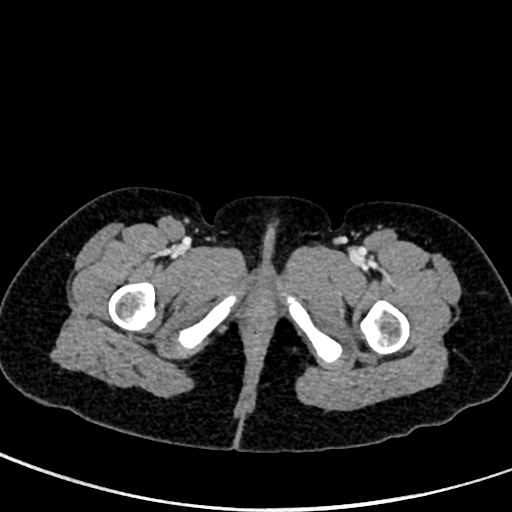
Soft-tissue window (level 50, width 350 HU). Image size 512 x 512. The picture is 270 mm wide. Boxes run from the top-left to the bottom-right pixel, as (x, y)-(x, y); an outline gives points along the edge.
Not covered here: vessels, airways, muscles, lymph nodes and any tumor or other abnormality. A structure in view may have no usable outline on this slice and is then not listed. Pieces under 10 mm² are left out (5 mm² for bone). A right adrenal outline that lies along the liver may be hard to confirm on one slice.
CT, axial slice, 4-year-old female, contrast given.
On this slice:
| Organ or tissue | Where |
|---|---|
| Right proximal femur | (108, 282)-(155, 330) |
| Rectum | (250, 323)-(262, 336) |
| Left proximal femur | (360, 300)-(410, 354) |
| Other bones | outline (230, 296) (234, 297) (234, 301) (229, 307) (229, 310) (226, 315) (193, 347) (188, 348) (184, 346) (179, 340) (180, 333) (183, 330) (199, 323) (216, 306); outline (289, 297) (293, 298) (302, 307) (312, 325) (318, 331) (333, 340) (340, 346) (340, 354) (334, 360) (329, 362) (326, 361) (318, 354) (308, 335) (290, 313) (290, 304) (288, 302) |
| Skin surface | outline (135, 186) (185, 194) (207, 210) (246, 196) (280, 195) (310, 200) (334, 215) (370, 201) (407, 202) (446, 214) (475, 238) (510, 286) (510, 385) (488, 402) (446, 423) (374, 447) (273, 456) (194, 451) (141, 441) (94, 427) (70, 413) (24, 397) (1, 377) (1, 292) (36, 247) (70, 214) (106, 192) |